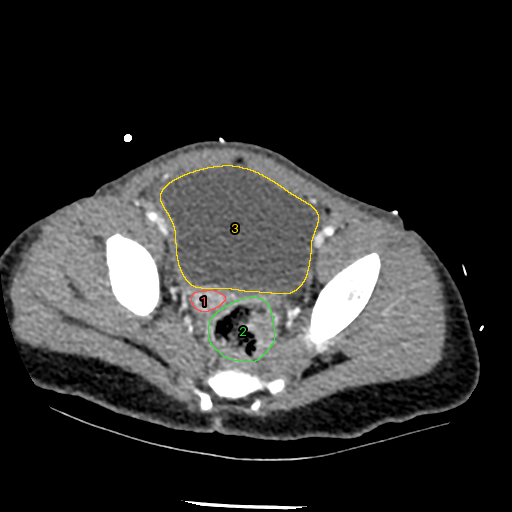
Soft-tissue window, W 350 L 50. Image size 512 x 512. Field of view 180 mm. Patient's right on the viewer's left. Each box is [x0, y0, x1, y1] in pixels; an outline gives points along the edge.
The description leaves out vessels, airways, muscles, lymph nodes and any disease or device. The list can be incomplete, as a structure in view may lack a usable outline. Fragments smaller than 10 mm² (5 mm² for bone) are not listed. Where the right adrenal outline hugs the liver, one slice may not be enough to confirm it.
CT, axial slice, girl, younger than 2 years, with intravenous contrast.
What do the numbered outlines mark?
1: uterus with cervix
2: rectum
3: bladder
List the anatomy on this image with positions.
The bladder is at outline 222,165 258,172 316,210 318,222 311,241 309,266 304,281 296,290 271,293 201,288 191,285 183,276 176,255 174,227 160,201 160,193 169,182 184,174. Rectum at outline 250,296 261,298 269,305 273,319 274,340 267,351 255,361 229,359 211,345 208,338 208,325 211,317 217,311 231,302. Uterus with cervix at [191, 290, 225, 311]. The bone is at outline 116,234 142,246 156,266 159,286 158,300 153,309 146,315 138,315 121,304 112,290 107,264 106,242; [197, 391, 211, 409]; [208, 371, 262, 397]; [267, 379, 283, 393]; outline 372,253 378,255 380,267 367,302 343,329 328,338 318,348 306,336 309,333 312,311 320,292 332,279 341,275 355,261. Body surface (skin) at outline 216,139 249,142 281,154 346,194 394,214 431,247 459,289 477,347 477,376 459,403 439,413 351,438 266,441 161,427 58,393 36,380 1,309 4,303 1,246 37,220 155,156 186,144.